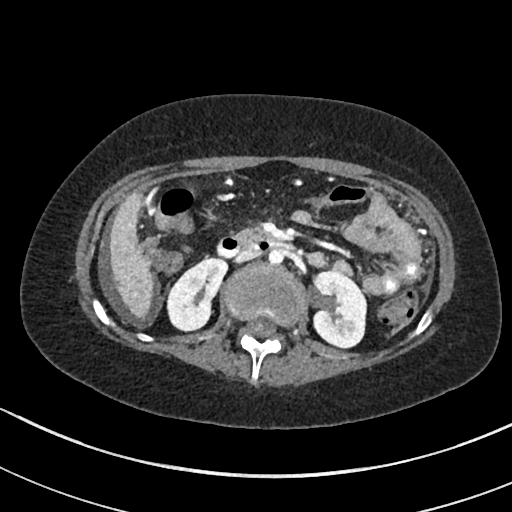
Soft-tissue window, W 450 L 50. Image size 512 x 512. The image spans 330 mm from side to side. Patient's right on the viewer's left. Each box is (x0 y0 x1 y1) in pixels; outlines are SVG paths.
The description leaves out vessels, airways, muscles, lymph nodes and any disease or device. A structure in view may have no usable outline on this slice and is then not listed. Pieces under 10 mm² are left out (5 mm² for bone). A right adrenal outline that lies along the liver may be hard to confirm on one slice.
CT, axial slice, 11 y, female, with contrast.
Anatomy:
| Structure | Location |
|---|---|
| Spinal canal | outline M258 318H266L272 320L275 324V331L267 337L261 338L255 336L251 331V324L255 319Z |
| Liver | outline M136 193H141L144 197L135 219L134 246L143 257L152 282L151 303L142 318L135 315L120 296L112 276L109 255L110 237L117 212L123 201Z |
| Pancreas | outline M253 228H258L262 232L248 242L247 249L241 250V239L239 236L240 233L244 230Z |
| Duodenum | outline M230 235L236 236L238 238L240 248L236 255L230 258H224L217 253V244L222 237Z; outline M265 233L270 234L277 242H287L295 247L292 249L286 247H275L264 252L251 250L249 248L250 242L253 239Z |
| Small intestine | (291 210 311 224); outline M314 252H320L322 254L323 259L326 263L325 266L317 268L308 262L307 256Z; (333 260 352 275); outline M376 192L384 195L395 215L411 226L421 247V271L418 278L412 283H403L395 292L384 296L368 292L363 282L368 276H380L391 272L398 266L397 260L389 251L372 253L342 233L356 214L367 211L371 197Z |
| Large intestine | outline M160 249H170L177 251L183 257L182 265L170 276H166L157 272L152 265V254L156 250Z; outline M174 186L189 188L195 194V202L191 210L194 230L189 234L164 231L156 223L155 216L160 194L167 188Z; (182 245 192 254); outline M338 183L365 187L370 189L372 192L366 200L357 203H338L324 207H315L305 202L307 198L325 196Z; outline M408 287H411L416 290L418 294L417 310L413 317L408 321L399 324L390 325L382 323L378 319V309L380 306L386 300L399 295Z |
| Right kidney | outline M209 258H221L228 267L211 299L209 318L198 329L192 331L178 329L168 316L167 301L170 291L176 281L187 270Z |
| Left kidney | outline M321 272H337L347 276L356 284L366 299L364 333L360 341L351 347L342 348L329 343L314 328L313 316L317 311L324 310L331 313L336 308V297L331 294L320 293L314 283L315 276Z |
| Bones | (94 301 109 323); (139 334 151 340); outline M244 335L252 337L261 344L267 340L275 339L280 344V348L276 352H269L262 358L259 365L257 377L255 379L252 376L254 364L252 355L241 344V339Z; (415 313 431 333) |
| Skin surface | outline M215 94H278L360 104L408 122L443 150L462 176L477 206L493 251L499 280V339L492 357L477 375L434 399L373 419L307 429H242L172 419L135 409L72 379L40 352L22 321L20 284L30 240L53 195L78 164L128 120L170 102Z |